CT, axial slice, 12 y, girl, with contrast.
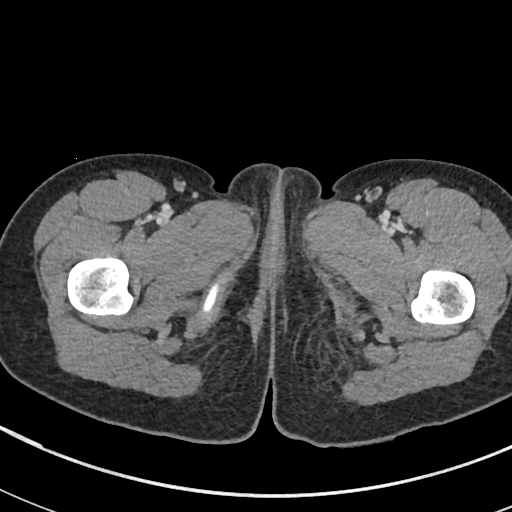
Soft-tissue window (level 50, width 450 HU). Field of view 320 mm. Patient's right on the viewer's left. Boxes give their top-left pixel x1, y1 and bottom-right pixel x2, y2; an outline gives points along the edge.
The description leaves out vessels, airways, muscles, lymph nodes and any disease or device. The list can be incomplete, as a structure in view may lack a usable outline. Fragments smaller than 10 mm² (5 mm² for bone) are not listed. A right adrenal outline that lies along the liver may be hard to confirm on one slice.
On this slice:
Right proximal femur: outline [100, 257, 119, 258, 128, 269, 127, 290, 132, 296, 132, 302, 129, 310, 124, 314, 84, 313, 76, 309, 68, 299, 67, 277, 71, 268, 82, 260]; 12.9 cm²
Left proximal femur: outline [433, 269, 456, 272, 470, 281, 475, 292, 475, 305, 471, 316, 465, 321, 455, 324, 431, 324, 416, 321, 412, 317, 410, 304, 418, 294, 421, 277, 425, 272]; 11.6 cm²
Other bones: x1=204 y1=285 x2=217 y2=311
Skin surface: outline [129, 153, 157, 154, 190, 162, 220, 185, 249, 166, 269, 163, 301, 168, 327, 187, 360, 166, 395, 158, 449, 162, 487, 176, 511, 195, 510, 400, 455, 423, 420, 429, 389, 441, 358, 447, 324, 448, 285, 435, 268, 419, 263, 420, 245, 439, 222, 445, 149, 435, 93, 421, 28, 390, 0, 364, 1, 230, 22, 203, 58, 171, 89, 158]